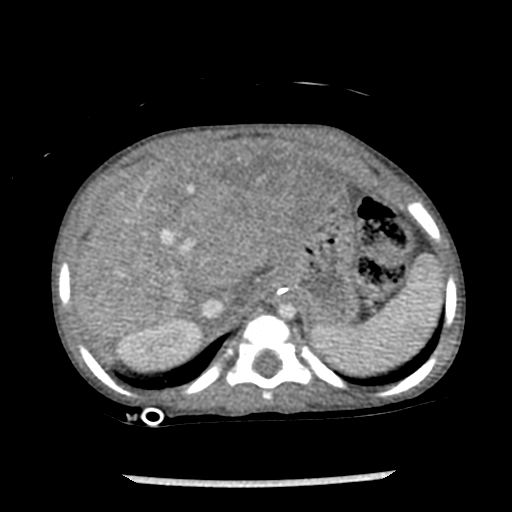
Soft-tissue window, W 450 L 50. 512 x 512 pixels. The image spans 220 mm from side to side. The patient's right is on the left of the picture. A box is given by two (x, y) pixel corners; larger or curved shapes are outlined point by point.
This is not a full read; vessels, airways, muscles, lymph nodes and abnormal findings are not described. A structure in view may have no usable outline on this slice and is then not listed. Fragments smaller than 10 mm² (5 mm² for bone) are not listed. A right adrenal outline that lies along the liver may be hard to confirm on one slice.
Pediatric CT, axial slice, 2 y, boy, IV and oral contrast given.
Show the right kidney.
Outline (171, 319) (188, 320) (200, 328) (201, 344) (192, 357) (174, 367) (147, 372) (134, 370) (121, 360) (117, 346) (124, 337) (157, 322).
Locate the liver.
Outline (236, 137) (274, 138) (309, 146) (362, 170) (371, 177) (371, 183) (365, 184) (348, 175) (329, 181) (311, 203) (303, 233) (286, 242) (264, 266) (236, 285) (221, 323) (207, 336) (193, 319) (166, 317) (118, 339) (115, 351) (120, 366) (103, 362) (88, 346) (78, 328) (72, 298) (76, 254) (96, 216) (128, 180) (150, 164) (197, 144).
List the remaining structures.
- Right lung: outline (223, 336) (225, 336) (225, 338) (207, 366) (196, 377) (180, 385) (163, 387) (159, 389) (148, 389) (135, 386) (120, 376) (151, 377) (168, 372) (190, 361) (211, 343)
- Vertebral canal: (254, 352)-(281, 374)
- Esophagus: (274, 283)-(292, 298)
- Stomach: outline (335, 182) (344, 186) (353, 217) (354, 251) (349, 278) (357, 301) (357, 312) (349, 321) (311, 321) (282, 260) (285, 250) (308, 228) (316, 200)
- Spleen: outline (425, 250) (433, 253) (442, 266) (444, 293) (435, 325) (423, 344) (401, 364) (372, 375) (349, 375) (331, 365) (312, 343) (310, 327) (323, 321) (359, 324) (377, 316) (401, 292) (412, 264)
- Left lung: outline (437, 329) (438, 339) (435, 347) (429, 354) (429, 356) (414, 371) (408, 375) (395, 381) (379, 385) (362, 384) (351, 381) (349, 379) (362, 380) (366, 378) (386, 375) (394, 370) (397, 370) (421, 351)
- Large bowel: outline (363, 190) (376, 194) (396, 208) (409, 223) (415, 238) (415, 247) (401, 282) (387, 300) (373, 309) (367, 309) (362, 304) (352, 280) (357, 243) (353, 207)
- Bone: (59, 264)-(69, 303); outline (81, 347) (89, 353) (109, 378) (118, 387) (128, 392) (129, 395) (112, 388) (102, 381) (90, 369) (84, 360) (80, 350); (187, 362)-(221, 393); outline (262, 315) (272, 316) (282, 321) (287, 327) (289, 334) (284, 342) (293, 345) (296, 359) (310, 373) (307, 383) (282, 381) (272, 388) (264, 388) (252, 382) (240, 382) (231, 385) (226, 379) (228, 373) (235, 370) (240, 356) (240, 344) (250, 342) (244, 337) (248, 324) with a hole (266, 347) (274, 350) (283, 363) (282, 368) (269, 379) (251, 369) (254, 357); (263, 392)-(269, 397); outline (304, 346) (341, 381) (343, 385) (341, 387) (333, 385) (317, 375) (309, 362) (301, 354) (302, 348); outline (432, 358) (435, 361) (431, 369) (415, 385) (397, 393) (381, 395) (382, 393) (397, 386); (408, 203)-(439, 238); (446, 279)-(456, 323)
- Body surface (skin): outline (252, 122) (321, 124) (342, 130) (374, 148) (408, 174) (441, 215) (461, 265) (465, 317) (461, 338) (449, 366) (422, 393) (395, 403) (353, 411) (173, 417) (158, 407) (125, 407) (117, 403) (95, 389) (70, 360) (54, 319) (50, 274) (60, 224) (80, 185) (105, 160) (154, 134) (188, 126)